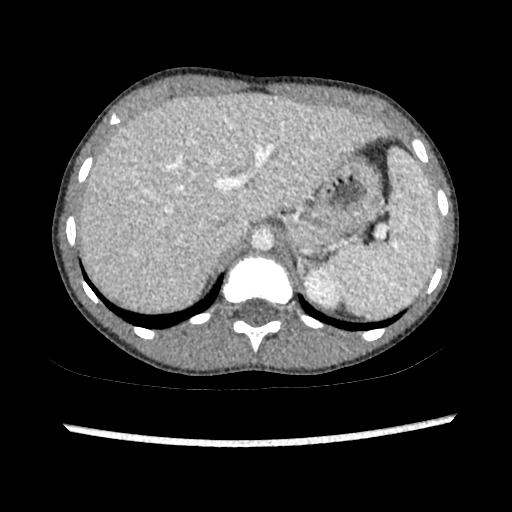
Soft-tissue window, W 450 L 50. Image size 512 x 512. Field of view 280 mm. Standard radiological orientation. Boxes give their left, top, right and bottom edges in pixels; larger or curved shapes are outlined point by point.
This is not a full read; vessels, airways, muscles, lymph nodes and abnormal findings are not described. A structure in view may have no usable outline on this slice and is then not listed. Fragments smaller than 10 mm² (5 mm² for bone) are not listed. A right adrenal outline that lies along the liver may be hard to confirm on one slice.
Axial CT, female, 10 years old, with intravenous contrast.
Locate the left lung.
Outline (303, 300) (316, 312) (332, 320) (358, 325) (374, 325) (376, 323) (384, 324) (381, 326) (373, 326) (371, 328) (346, 329) (323, 321) (311, 315) (303, 307); 1.4 cm².
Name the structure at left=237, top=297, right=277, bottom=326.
Spinal canal.
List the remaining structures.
- Liver: outline (222, 92) (264, 94) (367, 112) (381, 119) (390, 132) (352, 150) (302, 202) (258, 220) (213, 267) (199, 298) (190, 306) (163, 313) (121, 307) (94, 285) (80, 256) (81, 203) (98, 155) (113, 134) (148, 108) (175, 97); 121.1 cm²
- Right lung: outline (216, 285) (218, 285) (218, 289) (215, 298) (202, 311) (194, 313) (184, 319) (181, 319) (170, 325) (166, 325) (164, 327) (145, 327) (143, 325) (135, 325) (130, 321) (127, 321) (121, 315) (112, 310) (108, 305) (110, 304) (126, 312) (132, 312) (134, 314) (139, 314) (142, 316) (165, 317) (171, 316) (173, 314) (183, 314) (197, 306) (214, 289); 3.1 cm²
- Pancreas: outline (292, 214) (301, 217) (331, 234) (340, 236) (342, 240) (322, 251) (315, 251) (307, 247) (292, 243) (288, 237) (286, 226) (283, 221) (283, 218) (285, 216); 3.8 cm²
- Left adrenal gland: left=297, top=256, right=316, bottom=283
- Stomach: outline (353, 154) (369, 160) (381, 175) (383, 205) (361, 230) (349, 235) (340, 235) (310, 221) (302, 213) (314, 201) (324, 178); 13.2 cm²
- Left kidney: left=303, top=264, right=340, bottom=311; 3.8 cm²
- Spleen: outline (393, 145) (416, 161) (432, 188) (437, 207) (437, 250) (431, 272) (416, 297) (393, 315) (370, 320) (343, 307) (340, 285) (326, 262) (352, 244) (388, 243) (392, 183) (386, 157); 30.7 cm²
- Bones: left=65, top=216, right=76, bottom=244; left=78, top=158, right=92, bottom=181; left=82, top=282, right=98, bottom=302; left=110, top=114, right=119, bottom=124; left=134, top=327, right=154, bottom=339; left=190, top=313, right=210, bottom=324; left=223, top=257, right=291, bottom=303; outline (237, 321) (243, 321) (252, 327) (259, 327) (271, 321) (278, 321) (280, 322) (280, 327) (275, 332) (268, 332) (265, 334) (262, 337) (257, 349) (254, 350) (249, 337) (243, 332) (237, 332) (234, 330) (233, 325); left=301, top=315, right=322, bottom=328; left=363, top=329, right=384, bottom=341; left=412, top=140, right=427, bottom=162; left=427, top=268, right=442, bottom=293; left=437, top=190, right=448, bottom=215
- Skin surface: outline (180, 67) (350, 82) (385, 94) (417, 121) (445, 163) (453, 184) (458, 214) (457, 252) (451, 277) (436, 306) (418, 326) (381, 353) (327, 373) (285, 375) (241, 371) (192, 376) (165, 371) (137, 359) (109, 340) (81, 313) (64, 285) (52, 243) (54, 211) (68, 162) (92, 123) (119, 94) (151, 74)